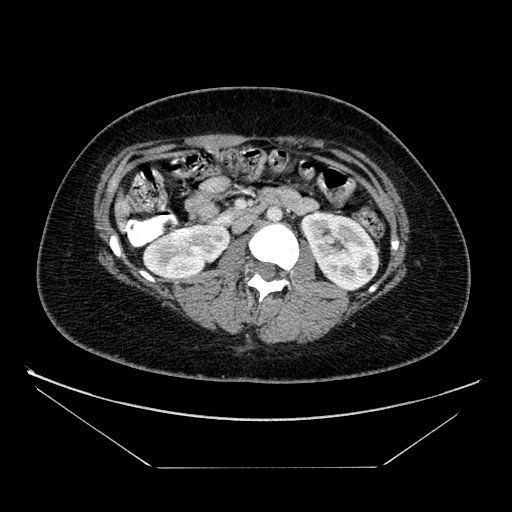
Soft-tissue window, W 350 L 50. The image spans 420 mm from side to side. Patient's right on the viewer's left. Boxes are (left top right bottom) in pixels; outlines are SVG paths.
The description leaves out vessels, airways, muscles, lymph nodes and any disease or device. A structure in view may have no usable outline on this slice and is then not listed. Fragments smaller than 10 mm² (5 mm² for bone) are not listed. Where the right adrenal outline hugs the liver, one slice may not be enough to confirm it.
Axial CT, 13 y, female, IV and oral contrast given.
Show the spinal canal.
Outline M259 263H266L271 265L274 269V275L270 278L262 277L258 273L256 268V265Z.
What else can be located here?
Liver: outline M120 191L122 193L125 214L124 230L122 232L118 227L115 214L116 198Z; about 2.2 cm² on this slice
Large intestine: outline M148 163H155L159 166L169 206L181 223L147 243L135 247L126 238L128 222L126 194L139 169Z; outline M252 146L282 148L313 162L337 168L352 176L357 181V188L338 211L289 185L241 180L228 174L203 177L188 193L183 194L178 190L166 164L171 158Z; outline M362 207H368L372 209L381 219L385 227V233L381 239H378L351 215L356 210Z; about 66.5 cm² on this slice
Right kidney: outline M210 224L224 227L228 231L229 242L218 256L211 261H206L195 275L184 278H167L154 273L144 263V251L160 237L180 228Z; about 22.4 cm² on this slice
Small intestine: outline M217 176H227L231 179L229 187L213 198V203L218 211L215 215L205 221L192 219L183 207L184 201L196 191L198 186L203 181L208 178Z; about 8.6 cm² on this slice
Duodenum: outline M265 186H286L294 190L303 198H313L319 206L314 211L297 215L287 209L274 205H268L261 213H247L241 215L233 220L228 226L210 221L215 216L230 208H249L257 205L260 202L258 192Z; about 11.2 cm² on this slice
Left kidney: outline M318 213L349 218L355 221L371 239L377 252L378 265L375 273L361 286L351 290L339 286L318 264L301 223L306 216Z; about 27.4 cm² on this slice
Skeleton: (110 236 120 255); (140 271 153 281); outline M256 274L266 282L283 279L287 283L280 290L271 291L260 300L259 291L255 287L248 285L247 283Z; outline M276 223L286 227L293 234L298 245V257L295 263L288 270L276 263L258 259L250 249L249 244L254 235L266 226Z; (392 241 398 248)
Outer skin contour: outline M220 86H276L332 96L376 118L408 148L449 204L469 255V298L459 327L447 343L422 361L358 379L301 385L223 380L211 383L154 375L107 361L76 346L56 329L40 301L36 262L52 201L74 160L96 134L123 114L160 98Z